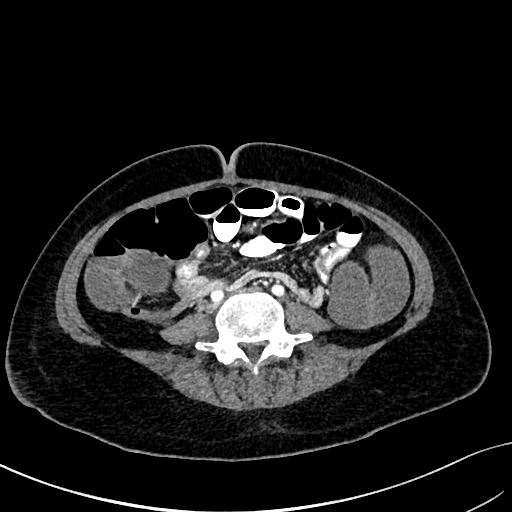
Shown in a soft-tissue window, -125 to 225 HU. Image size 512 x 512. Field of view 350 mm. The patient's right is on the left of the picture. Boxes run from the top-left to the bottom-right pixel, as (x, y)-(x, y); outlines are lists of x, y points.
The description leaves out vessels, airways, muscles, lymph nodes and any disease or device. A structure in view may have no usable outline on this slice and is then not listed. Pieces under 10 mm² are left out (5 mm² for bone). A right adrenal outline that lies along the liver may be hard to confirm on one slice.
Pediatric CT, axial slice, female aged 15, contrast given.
Anatomy:
[{"structure": "small intestine", "location": ["outline (218, 186) (229, 186) (236, 192) (246, 186) (256, 186) (301, 198) (314, 205) (322, 201) (335, 202) (365, 219) (365, 229) (359, 242) (332, 266) (319, 307) (300, 299) (279, 279) (268, 276) (254, 277) (230, 292) (213, 289) (191, 306) (186, 299) (175, 294) (172, 289) (174, 266) (189, 259) (203, 244) (209, 246) (210, 253) (199, 263) (199, 276) (207, 275) (209, 279) (226, 276) (234, 281) (254, 267) (259, 271) (287, 274) (299, 287) (308, 287) (310, 291) (323, 283) (313, 261) (333, 239) (331, 235) (323, 233) (261, 257) (243, 255) (238, 248) (245, 240) (257, 235) (260, 224) (287, 216) (275, 208) (266, 217) (249, 219) (229, 241) (220, 241) (188, 199) (190, 192)"]},
{"structure": "large intestine", "location": ["outline (178, 196) (185, 196) (191, 209) (208, 226) (207, 240) (188, 258) (167, 260) (172, 271) (165, 291) (149, 294) (125, 279) (123, 282) (134, 295) (134, 306) (164, 310) (186, 301) (186, 307) (172, 319) (171, 325) (95, 307) (86, 295) (83, 278) (97, 241) (120, 216) (140, 206) (158, 204)", "outline (375, 243) (386, 244) (401, 253) (409, 277) (407, 301) (395, 316) (382, 323) (364, 328) (344, 327) (331, 318) (327, 309) (332, 275) (339, 264) (352, 260) (361, 266) (371, 280) (370, 267) (364, 253) (369, 245)"]},
{"structure": "bones", "location": ["outline (255, 292) (267, 294) (280, 305) (283, 311) (283, 326) (289, 334) (308, 333) (311, 339) (295, 343) (287, 357) (271, 354) (261, 360) (262, 352) (270, 342) (267, 339) (256, 342) (239, 341) (237, 346) (248, 360) (237, 357) (227, 364) (218, 359) (211, 345) (204, 345) (206, 349) (196, 347) (198, 342) (207, 344) (218, 340) (216, 316) (230, 297) (240, 293)"]},
{"structure": "skin surface", "location": ["outline (254, 142) (293, 146) (345, 162) (398, 191) (436, 224) (459, 259) (489, 331) (491, 359) (480, 386) (462, 399) (357, 441) (297, 455) (251, 461) (157, 457) (126, 451) (60, 425) (20, 401) (12, 391) (4, 368) (12, 315) (32, 266) (72, 209) (107, 178) (147, 156) (194, 144) (228, 153)"]}]